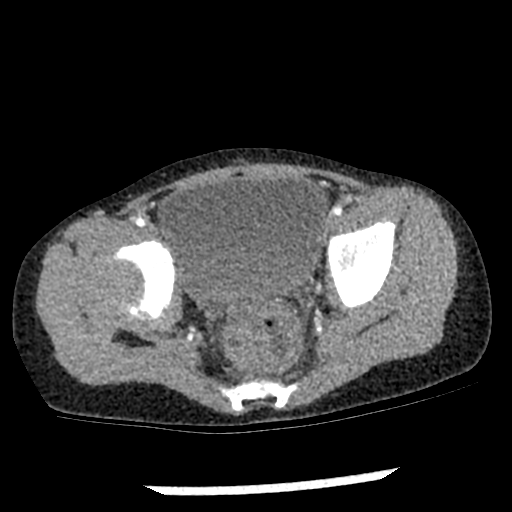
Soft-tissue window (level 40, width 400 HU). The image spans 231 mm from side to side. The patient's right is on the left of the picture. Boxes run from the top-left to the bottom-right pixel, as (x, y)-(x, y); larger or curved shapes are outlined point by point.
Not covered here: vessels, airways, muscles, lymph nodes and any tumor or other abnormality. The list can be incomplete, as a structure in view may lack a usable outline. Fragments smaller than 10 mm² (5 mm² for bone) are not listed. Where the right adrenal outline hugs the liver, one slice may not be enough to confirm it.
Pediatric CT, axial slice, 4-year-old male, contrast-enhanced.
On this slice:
[{"structure": "urinary bladder", "location": ["outline (262, 176) (301, 177) (318, 187) (325, 197) (320, 243) (310, 275) (295, 289) (262, 299) (223, 304) (195, 301) (181, 279) (164, 235) (158, 211) (160, 202) (175, 190) (197, 182)"]},
{"structure": "rectum", "location": ["outline (262, 302) (278, 302) (293, 312) (303, 331) (303, 351) (293, 366) (282, 371) (269, 374) (241, 372) (231, 367) (220, 353) (219, 327) (230, 311) (243, 305)"]},
{"structure": "bones", "location": ["outline (151, 241) (159, 243) (168, 251) (174, 270) (170, 300) (155, 318) (140, 309) (137, 311) (137, 315) (130, 312) (129, 310) (132, 306) (137, 308) (140, 305) (140, 300) (144, 296) (144, 276) (133, 261) (116, 257) (117, 252) (124, 246)", "outline (252, 382) (275, 383) (284, 388) (292, 385) (295, 385) (296, 387) (289, 394) (286, 402) (281, 407) (278, 407) (275, 404) (277, 401) (277, 397) (269, 392) (262, 397) (258, 396) (254, 398) (244, 398) (241, 400) (241, 408) (238, 410) (234, 409) (232, 407) (232, 402) (229, 397) (222, 390) (231, 390) (238, 386) (249, 384)", "outline (388, 221) (394, 225) (394, 231) (392, 257) (385, 279) (370, 300) (349, 307) (341, 300) (331, 274) (328, 255) (330, 240) (335, 236)"]},
{"structure": "skin surface", "location": ["outline (229, 148) (280, 148) (306, 152) (412, 180) (447, 200) (464, 219) (475, 239) (489, 285) (490, 332) (476, 363) (456, 377) (402, 397) (318, 417) (236, 427) (154, 425) (100, 419) (69, 414) (50, 404) (32, 378) (13, 330) (16, 279) (30, 249) (66, 217) (140, 178) (179, 160)"]}]